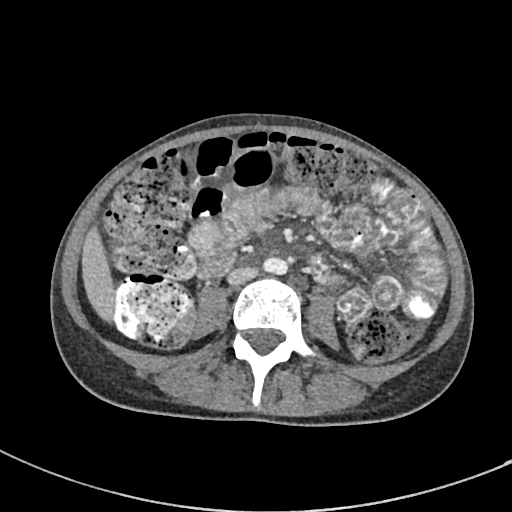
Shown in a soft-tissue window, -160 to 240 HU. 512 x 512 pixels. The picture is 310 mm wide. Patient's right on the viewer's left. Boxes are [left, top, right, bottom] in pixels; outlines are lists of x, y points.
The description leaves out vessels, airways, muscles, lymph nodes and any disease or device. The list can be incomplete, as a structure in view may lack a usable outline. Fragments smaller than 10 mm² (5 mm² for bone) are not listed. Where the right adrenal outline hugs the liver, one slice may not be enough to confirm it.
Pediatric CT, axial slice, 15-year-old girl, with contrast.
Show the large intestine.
Outline 171,146 179,147 176,171 190,196 189,212 181,236 191,248 197,264 192,278 178,281 189,289 194,298 195,319 188,341 177,350 145,345 117,328 116,283 124,275 109,265 101,221 121,180 147,157; outline 266,130 312,138 352,150 375,162 380,169 379,173 358,193 326,198 315,187 287,181 282,160 273,150 234,148 234,142 240,134; outline 400,303 405,306 413,318 425,324 419,339 403,354 390,361 364,363 356,359 350,351 347,341 353,324 375,306 382,310 389,310.
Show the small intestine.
Outline 222,135 233,137 232,146 237,152 266,149 275,153 282,164 282,177 288,184 316,189 329,201 357,196 382,176 394,179 397,185 411,191 429,215 447,265 447,285 434,313 428,318 415,317 401,301 387,309 373,305 351,323 346,322 336,309 335,293 314,279 310,264 312,254 323,252 347,280 364,287 381,275 394,276 407,286 404,266 392,255 363,260 340,252 322,237 311,217 294,213 277,217 257,237 245,239 236,251 232,267 224,276 198,279 198,258 184,232 191,211 191,193 178,173 180,156 183,147.
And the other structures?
Liver: outline 92,224 97,226 105,262 113,284 114,301 113,318 111,322 103,319 93,307 88,298 83,278 83,245 87,232
Bones: outline 265,279 278,281 295,292 299,300 301,336 312,352 303,355 292,350 285,361 274,364 263,379 259,401 255,405 252,401 255,384 252,367 247,360 236,357 234,340 238,334 258,355 265,356 283,342 286,335 274,327 239,329 234,323 233,312 242,290
Skin surface: outline 237,113 298,116 348,132 413,173 449,215 471,271 473,325 467,353 458,373 448,387 424,407 387,421 319,427 176,417 133,411 108,403 87,390 65,365 52,330 50,284 58,246 80,204 116,165 157,139 205,118